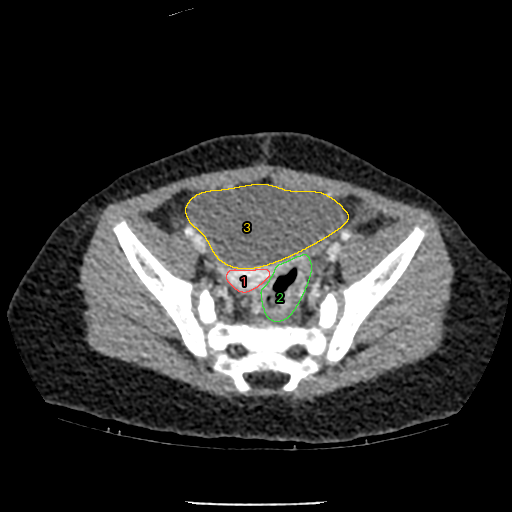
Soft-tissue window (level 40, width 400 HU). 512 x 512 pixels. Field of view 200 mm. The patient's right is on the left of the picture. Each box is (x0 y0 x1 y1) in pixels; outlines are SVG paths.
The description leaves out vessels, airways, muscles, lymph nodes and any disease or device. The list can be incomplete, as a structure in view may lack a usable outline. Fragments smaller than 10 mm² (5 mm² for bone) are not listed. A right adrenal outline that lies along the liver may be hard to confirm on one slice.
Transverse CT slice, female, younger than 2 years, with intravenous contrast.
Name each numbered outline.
1: uterus and cervix
2: rectum
3: urinary bladder
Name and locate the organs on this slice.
| Label | Position |
|---|---|
| Urinary bladder | outline M251 184L321 192L339 203L347 212L348 219L328 236L281 260L254 268L232 267L217 258L205 237L189 222L185 207L192 197L201 192Z; 14.8 cm² |
| Rectum | (260 254 311 321); 3.5 cm² |
| Uterus and cervix | (226 269 269 292); 1.2 cm² |
| Bones | outline M123 221L166 270L174 277L191 285L190 309L204 336L206 351L204 356L196 355L188 348L173 319L131 266L113 229Z; (198 290 215 323); outline M217 323L229 326L246 325L258 329L316 328L325 338V347L321 353L312 354L305 344L295 343L281 353L287 359L298 363L308 357L317 365V369L301 378L293 389H284L290 381L289 373L260 366L242 373L248 389L241 391L230 375L215 369L214 366L221 354L237 361L252 352L241 342H230L220 350L211 347L207 336Z; (319 293 337 328); outline M416 227L424 235L406 268L358 326L346 352L336 361L329 360L327 357L329 344L344 312L343 291L365 277Z |
| Skin surface | outline M257 131H295L323 138L407 182L438 203L486 254L510 274L506 302H510V306L489 358L467 398L451 414L400 431L339 443L197 439L128 427L74 411L54 403L38 388L14 337L10 305L22 277L56 227L94 194L140 166L214 137Z |